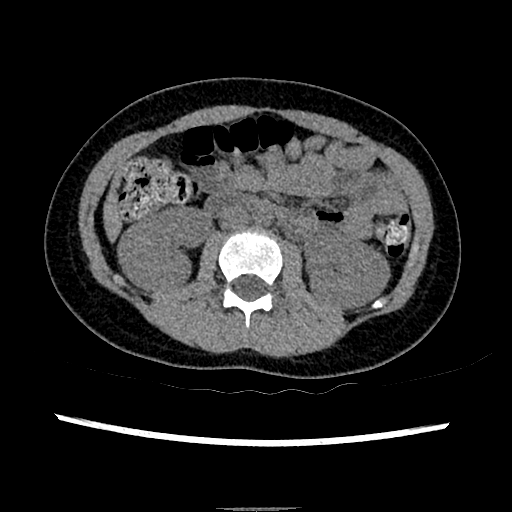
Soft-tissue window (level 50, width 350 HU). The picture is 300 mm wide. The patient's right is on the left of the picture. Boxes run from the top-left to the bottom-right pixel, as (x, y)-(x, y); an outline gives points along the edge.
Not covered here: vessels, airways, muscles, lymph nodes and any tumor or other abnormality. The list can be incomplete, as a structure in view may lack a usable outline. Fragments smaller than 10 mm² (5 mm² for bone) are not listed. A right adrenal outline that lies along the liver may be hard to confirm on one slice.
Axial CT, female, 9 years old.
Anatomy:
Vertebral canal: (236, 275)-(262, 299)
Liver: outline (120, 166) (123, 167) (123, 171) (117, 187) (115, 196) (115, 206) (122, 225) (119, 233) (112, 243) (108, 238) (105, 227) (104, 205) (114, 175); area 2.9 cm²
Duodenum: outline (219, 192) (248, 194) (259, 199) (283, 206) (286, 208) (287, 213) (284, 217) (279, 217) (262, 208) (245, 209) (235, 207) (221, 215) (212, 217) (206, 213) (204, 203) (209, 196); area 4.4 cm²
Small bowel: outline (317, 134) (324, 136) (328, 143) (338, 139) (346, 147) (363, 146) (370, 150) (375, 155) (373, 166) (390, 172) (405, 194) (405, 209) (394, 215) (373, 215) (371, 234) (367, 239) (336, 231) (321, 231) (301, 241) (293, 241) (285, 234) (284, 223) (293, 208) (344, 210) (350, 204) (347, 196) (310, 197) (273, 190) (206, 193) (200, 181) (178, 162) (179, 152) (183, 149) (195, 157) (212, 155) (224, 160) (233, 175) (241, 164) (250, 164) (259, 170) (255, 154) (273, 148) (283, 151) (295, 138) (303, 140); area 41.5 cm²
Large bowel: outline (137, 156) (166, 157) (171, 162) (171, 168) (174, 171) (182, 172) (199, 182) (199, 195) (186, 203) (167, 203) (158, 210) (136, 219) (123, 219) (118, 208) (117, 197) (125, 183) (126, 164); outline (260, 114) (272, 115) (291, 122) (294, 127) (293, 137) (283, 146) (259, 149) (251, 153) (237, 163) (234, 172) (228, 167) (230, 160) (228, 155) (218, 152) (195, 155) (182, 143) (182, 134) (190, 126) (218, 123) (227, 125) (246, 116); (373, 211)-(411, 258); area 29.3 cm²
Right kidney: outline (178, 207) (197, 208) (211, 223) (202, 242) (180, 248) (191, 262) (189, 275) (181, 286) (167, 291) (151, 291) (139, 287) (126, 276) (120, 264) (120, 239) (136, 222) (160, 211); area 19.1 cm²
Left kidney: outline (323, 233) (339, 234) (357, 240) (385, 259) (389, 266) (389, 278) (379, 294) (352, 308) (335, 307) (314, 296) (306, 270) (304, 245) (312, 236); area 17.1 cm²
Bone: (219, 233)-(281, 283); outline (228, 289) (239, 298) (247, 302) (255, 301) (258, 298) (269, 294) (271, 297) (271, 307) (268, 310) (265, 310) (263, 308) (254, 309) (249, 315) (249, 324) (246, 325) (245, 314) (242, 309) (235, 305) (228, 307) (224, 306) (224, 293)
Body surface (skin): outline (225, 77) (304, 82) (352, 96) (401, 122) (431, 156) (457, 216) (461, 244) (459, 274) (451, 301) (441, 318) (406, 352) (367, 371) (327, 379) (292, 379) (247, 369) (174, 367) (132, 355) (109, 344) (85, 326) (59, 296) (46, 264) (44, 231) (56, 186) (77, 152) (104, 123) (132, 102) (178, 84)